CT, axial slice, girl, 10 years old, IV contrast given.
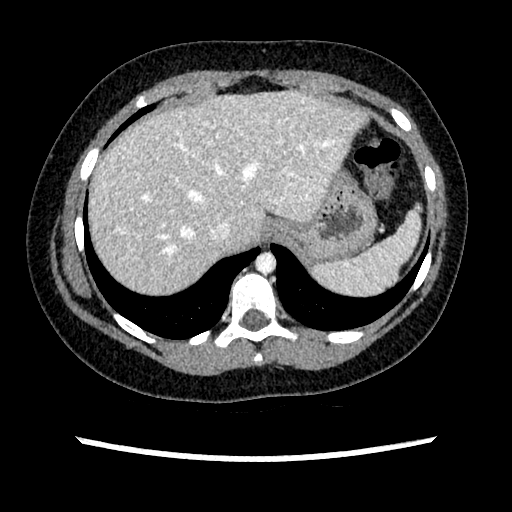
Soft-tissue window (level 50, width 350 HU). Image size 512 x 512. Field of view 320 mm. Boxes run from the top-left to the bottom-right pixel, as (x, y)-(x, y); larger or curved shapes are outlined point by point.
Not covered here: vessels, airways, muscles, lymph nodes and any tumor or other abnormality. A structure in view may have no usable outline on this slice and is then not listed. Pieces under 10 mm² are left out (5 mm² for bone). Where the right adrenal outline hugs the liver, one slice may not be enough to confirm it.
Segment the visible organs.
[{"structure": "spinal canal", "location": ["outline (251, 309) (259, 310) (264, 314) (266, 318) (265, 326) (255, 331) (246, 329) (240, 323) (240, 317) (243, 313)"]},
{"structure": "right lung", "location": ["outline (87, 235) (103, 269) (126, 290) (148, 298) (166, 298) (184, 292) (197, 284) (221, 260) (254, 249) (258, 253) (231, 280) (227, 302) (219, 318) (204, 331) (174, 339) (141, 327) (108, 302) (88, 264) (85, 245)", "(129, 110)-(146, 121)"]},
{"structure": "left lung", "location": ["outline (273, 244) (288, 250) (320, 288) (346, 298) (379, 296) (399, 284) (415, 266) (417, 270) (405, 294) (376, 319) (345, 329) (317, 329) (298, 320) (283, 305) (276, 283) (278, 262) (271, 249)"]},
{"structure": "esophagus", "location": ["outline (267, 216) (278, 217) (280, 221) (280, 227) (277, 234) (270, 241) (264, 242) (258, 239) (258, 232) (261, 224)"]},
{"structure": "liver", "location": ["outline (276, 90) (315, 94) (359, 108) (369, 116) (313, 216) (299, 222) (269, 213) (260, 223) (249, 247) (220, 256) (192, 283) (178, 291) (147, 295) (119, 282) (96, 252) (88, 215) (90, 182) (106, 149) (129, 126) (164, 108) (220, 94)"]},
{"structure": "spleen", "location": ["outline (415, 201) (421, 202) (423, 207) (421, 232) (411, 257) (399, 268) (398, 280) (393, 286) (375, 295) (353, 296) (332, 291) (310, 275) (309, 269) (314, 264) (356, 256) (394, 234)"]},
{"structure": "stomach", "location": ["outline (341, 169) (350, 174) (372, 204) (377, 220) (375, 235) (363, 250) (354, 255) (307, 263) (293, 246) (277, 237) (282, 219) (297, 223) (311, 220) (320, 209)"]},
{"structure": "large intestine", "location": ["outline (375, 135) (392, 136) (401, 143) (403, 148) (399, 175) (391, 199) (385, 207) (376, 205) (371, 200) (362, 184) (362, 173) (352, 163) (355, 149) (367, 144)"]},
{"structure": "skeleton", "location": ["(74, 218)-(83, 249)", "outline (94, 149) (96, 149) (98, 152) (96, 162) (89, 175) (85, 179) (83, 179) (80, 174) (81, 166) (88, 153)", "outline (116, 314) (136, 325) (154, 341) (145, 341) (125, 330) (116, 320)", "(137, 97)-(145, 106)", "(190, 332)-(209, 345)", "outline (249, 274) (258, 275) (268, 282) (275, 303) (273, 318) (279, 326) (292, 333) (295, 336) (294, 339) (280, 335) (268, 335) (260, 340) (252, 340) (240, 336) (234, 338) (224, 347) (216, 344) (216, 339) (231, 323) (233, 287) (241, 278) with a hole (247, 309) (262, 310) (272, 319) (271, 323) (258, 331) (249, 331) (239, 326) (238, 320)", "outline (344, 331) (360, 332) (361, 335) (356, 340) (348, 343) (336, 343) (328, 338) (328, 336) (331, 333)", "(392, 109)-(410, 130)", "outline (428, 254) (430, 255) (430, 265) (426, 276) (423, 281) (416, 288) (414, 288) (414, 283) (418, 272) (424, 259)", "(424, 166)-(435, 190)"]},
{"structure": "outer skin contour", "location": ["outline (203, 40) (323, 40) (370, 50) (392, 61) (419, 85) (445, 126) (459, 156) (467, 188) (467, 227) (461, 261) (445, 307) (431, 331) (409, 354) (384, 371) (353, 385) (318, 395) (288, 395) (212, 404) (157, 399) (126, 389) (92, 369) (68, 347) (46, 317) (28, 270) (26, 228) (36, 182) (56, 138) (89, 92) (116, 68) (158, 48)"]}]